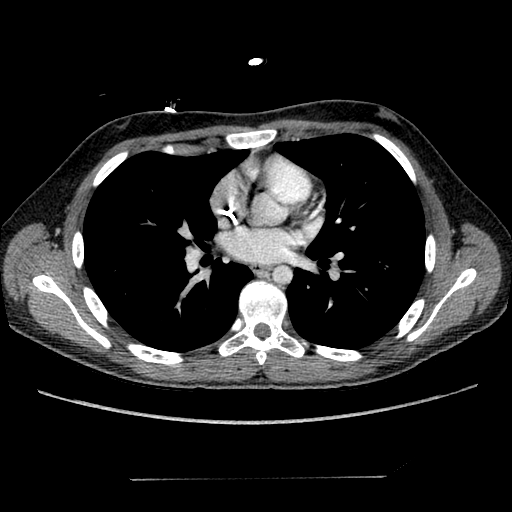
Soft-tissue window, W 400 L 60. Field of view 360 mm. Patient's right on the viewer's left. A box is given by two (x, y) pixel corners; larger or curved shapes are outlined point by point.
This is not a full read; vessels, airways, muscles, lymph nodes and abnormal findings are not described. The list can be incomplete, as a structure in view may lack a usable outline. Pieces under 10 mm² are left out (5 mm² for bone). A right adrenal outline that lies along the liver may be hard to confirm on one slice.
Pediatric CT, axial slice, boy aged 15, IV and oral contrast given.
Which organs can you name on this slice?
Right lung, heart, esophagus, spinal canal and left lung.
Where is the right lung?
Outline (226, 150) (245, 150) (247, 154) (222, 175) (211, 190) (207, 202) (216, 228) (213, 236) (204, 240) (208, 250) (198, 245) (185, 218) (175, 229) (187, 242) (183, 247) (183, 261) (189, 276) (172, 309) (181, 317) (182, 301) (197, 284) (204, 282) (210, 289) (214, 269) (211, 264) (201, 263) (206, 254) (224, 264) (233, 262) (246, 266) (252, 277) (239, 290) (235, 317) (220, 337) (186, 351) (153, 347) (128, 332) (112, 316) (90, 279) (84, 261) (84, 219) (88, 206) (98, 187) (123, 162) (137, 154) (159, 152) (188, 158) with a hole (146, 218) (158, 225) (156, 227) (143, 225).
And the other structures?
- Heart: outline (259, 151) (281, 155) (318, 177) (325, 187) (325, 213) (321, 226) (308, 245) (290, 261) (270, 263) (240, 259) (224, 251) (214, 239) (217, 221) (209, 200) (215, 186) (236, 165)
- Esophagus: (248, 263)-(270, 271)
- Spinal canal: (252, 323)-(271, 339)
- Left lung: outline (339, 134) (355, 134) (372, 140) (394, 158) (417, 195) (425, 231) (423, 274) (409, 306) (382, 335) (355, 348) (332, 347) (303, 337) (292, 323) (286, 295) (296, 269) (315, 276) (322, 274) (318, 260) (309, 257) (306, 250) (324, 225) (329, 194) (324, 181) (282, 154) (280, 145) (282, 142) with a hole (344, 198) (346, 201) (340, 213) (343, 219) (334, 224) with a hole (336, 251) (345, 254) (340, 266) (343, 269) (350, 267) (356, 272) (343, 274) (333, 282) (324, 270) (329, 263) (327, 258) with a hole (330, 295) (334, 299) (334, 304) (324, 313) (327, 298)
- Skeleton: outline (38, 275) (47, 275) (55, 282) (56, 285) (67, 296) (84, 322) (108, 340) (108, 347) (102, 345) (78, 323) (70, 307) (60, 297) (51, 292) (43, 292) (34, 285) (33, 279); (72, 233)-(83, 267); outline (86, 288) (90, 289) (97, 296) (106, 310) (105, 325) (102, 324) (95, 317) (88, 307) (84, 297) (84, 289); outline (124, 152) (126, 153) (125, 158) (99, 183) (95, 185) (94, 179) (104, 164) (114, 156); outline (131, 345) (142, 345) (156, 350) (173, 352) (181, 360) (176, 364) (168, 365) (157, 362) (149, 362) (140, 359) (136, 356) (129, 348); (165, 146)-(173, 153); outline (256, 281) (270, 284) (283, 294) (286, 307) (281, 328) (289, 336) (297, 339) (304, 349) (300, 357) (295, 357) (279, 348) (270, 348) (264, 351) (266, 358) (261, 364) (255, 356) (259, 350) (250, 346) (244, 346) (226, 356) (219, 352) (220, 344) (223, 341) (229, 340) (245, 327) (246, 323) (240, 310) (240, 295) (248, 284) with a hole (258, 323) (265, 323) (270, 327) (271, 334) (265, 339) (254, 334) (254, 327); (226, 130)-(275, 148); (233, 319)-(241, 330); (318, 346)-(360, 361); outline (375, 135) (379, 135) (389, 140) (401, 151) (407, 158) (413, 169) (415, 180) (411, 179) (398, 160) (374, 137); outline (418, 300) (423, 301) (423, 307) (419, 316) (411, 328) (406, 333) (398, 337) (398, 334) (400, 332) (399, 325) (401, 319) (409, 308); outline (470, 268) (472, 268) (476, 272) (476, 275) (472, 281) (466, 286) (458, 288) (453, 291) (444, 300) (433, 319) (428, 324) (428, 326) (417, 337) (409, 341) (408, 336) (425, 324) (429, 319) (434, 308) (450, 290) (461, 273) (464, 270); (425, 236)-(435, 270)
- Outer skin contour: outline (319, 100) (371, 102) (407, 119) (510, 231) (510, 295) (501, 314) (488, 327) (403, 375) (363, 387) (328, 391) (214, 391) (146, 387) (77, 365) (37, 345) (13, 328) (1, 295) (1, 226) (92, 132) (123, 116) (168, 107) (245, 113)